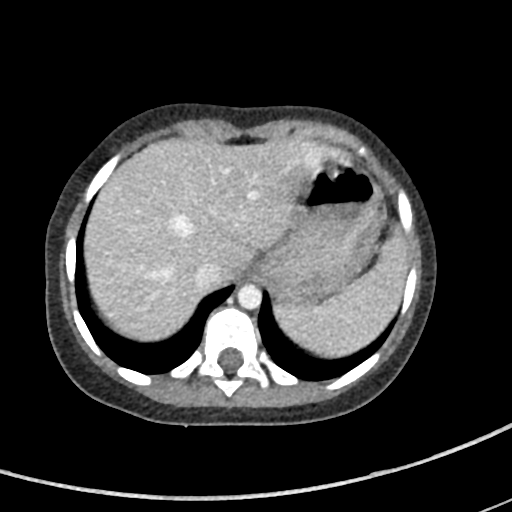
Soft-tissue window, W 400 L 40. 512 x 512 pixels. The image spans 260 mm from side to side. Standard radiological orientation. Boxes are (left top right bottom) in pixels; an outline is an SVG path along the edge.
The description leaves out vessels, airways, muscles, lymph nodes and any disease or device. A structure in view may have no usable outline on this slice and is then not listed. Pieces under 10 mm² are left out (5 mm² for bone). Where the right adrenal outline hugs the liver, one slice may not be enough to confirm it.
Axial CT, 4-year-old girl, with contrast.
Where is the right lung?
Outline M78 255L81 282L87 305L95 320L104 331L116 337L119 342H126L139 350L155 351L177 343L193 325L208 298L223 291L228 294L207 314L199 342L185 360L166 371L144 373L121 365L96 342L78 306L76 294Z.
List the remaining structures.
- Liver: outline M172 139L218 147H252L287 140H308L342 150L349 154L350 159L327 155L317 163L295 193L286 229L271 245L260 251L241 274L231 277L218 263H201L193 276L200 297L183 324L163 337L147 340L122 333L105 316L90 284L85 239L96 200L112 175L142 150Z
- Vertebral canal: (218 348 242 373)
- Left lung: outline M265 299L269 305L271 317L280 333L295 348L319 360L331 361L348 358L367 348L380 337H384L381 344L368 357L344 373L328 379H303L278 365L262 341L258 326V315Z
- Stomach: outline M326 158L353 163L369 173L382 190L386 218L367 265L352 282L314 303H283L263 279L260 261L290 226L302 183Z
- Spleen: outline M395 222L399 224L405 240L406 273L399 303L384 328L363 347L336 356L313 353L294 341L278 322L274 305L311 306L362 278L379 262L382 246L390 238Z
- Bone: (66 238 75 280); outline M74 311H76L83 320L99 351V354H97L88 345L80 333L74 319Z; outline M115 157H117V159L111 173L87 200L86 195L93 179L98 172Z; (118 368 150 385); (171 351 201 377); outline M229 308L245 314L253 326L256 340L255 359L267 381L264 387L255 377H241L238 375L237 371L244 363V359L242 352L236 347L228 346L219 352L216 362L222 370L220 376L200 372V368L206 359L205 342L208 322L215 314Z; (215 380 241 395); outline M263 352L266 358L271 363L293 376L296 379V382L293 384L285 385L276 382L272 376V373L268 365L260 360V355Z; outline M376 354L378 355V358L375 363L359 377L338 388H328V386Z; (398 193 411 229); (402 270 415 312)
- Body surface (skin): outline M177 103L308 105L337 110L372 130L396 155L413 180L425 205L434 237L436 276L433 299L421 335L402 369L381 393L359 409L332 419L296 425L160 424L130 415L87 395L60 364L48 333L45 305L46 232L58 198L75 169L116 127L151 108Z